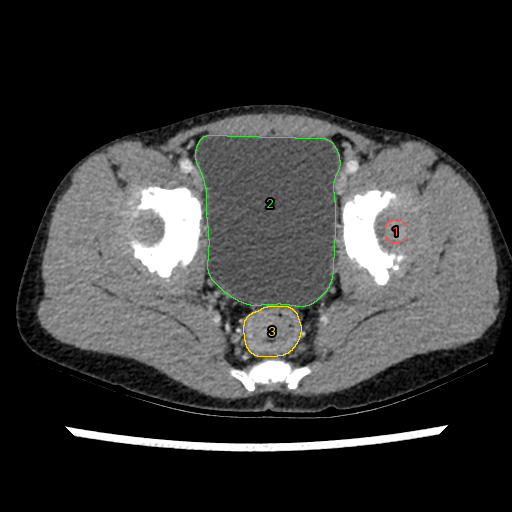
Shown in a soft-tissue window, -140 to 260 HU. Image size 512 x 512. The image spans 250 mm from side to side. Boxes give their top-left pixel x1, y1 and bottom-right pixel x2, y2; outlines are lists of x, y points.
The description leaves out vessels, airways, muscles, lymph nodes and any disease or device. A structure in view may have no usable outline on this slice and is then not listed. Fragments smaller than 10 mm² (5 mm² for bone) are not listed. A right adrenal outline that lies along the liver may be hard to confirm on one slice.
Transverse CT slice, 8-year-old male, with intravenous contrast.
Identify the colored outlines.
1: left femoral head
2: urinary bladder
3: rectum
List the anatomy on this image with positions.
| Organ or tissue | Where |
|---|---|
| Urinary bladder | outline [206, 135, 325, 138, 337, 149, 340, 165, 333, 183, 333, 273, 329, 287, 313, 303, 305, 306, 279, 303, 250, 305, 231, 297, 211, 279, 207, 269, 206, 189, 195, 159, 196, 146] |
| Rectum | outline [267, 306, 288, 306, 292, 308, 297, 313, 301, 325, 301, 332, 297, 343, 292, 350, 283, 355, 257, 356, 251, 353, 245, 344, 243, 333, 244, 320, 252, 312] |
| Left femoral head | x1=385 y1=219 x2=407 y2=242 |
| Other bones | outline [150, 187, 186, 188, 200, 204, 199, 235, 193, 257, 185, 265, 180, 260, 167, 277, 162, 277, 156, 271, 151, 272, 140, 259, 134, 256, 132, 246, 132, 242, 137, 242, 143, 246, 152, 247, 161, 241, 165, 233, 165, 222, 158, 213, 151, 208, 138, 208, 141, 203, 141, 191]; outline [269, 360, 281, 361, 287, 364, 292, 371, 305, 367, 310, 371, 298, 381, 297, 385, 294, 388, 288, 387, 288, 384, 285, 380, 273, 382, 269, 379, 267, 383, 255, 382, 254, 388, 251, 391, 248, 390, 242, 382, 231, 373, 232, 370, 236, 370, 248, 374, 255, 366]; outline [371, 190, 377, 190, 381, 195, 386, 191, 395, 195, 377, 213, 373, 223, 375, 237, 380, 249, 388, 255, 402, 256, 399, 261, 395, 258, 393, 260, 393, 264, 398, 267, 396, 270, 391, 267, 387, 269, 389, 277, 384, 284, 378, 284, 366, 268, 361, 266, 354, 258, 350, 258, 343, 239, 344, 206, 347, 202, 352, 201, 357, 194, 362, 196] |
| Skin surface | outline [253, 104, 304, 106, 411, 134, 435, 145, 469, 172, 485, 194, 510, 242, 511, 252, 510, 301, 495, 342, 482, 359, 429, 385, 363, 407, 311, 413, 237, 413, 177, 405, 128, 391, 49, 361, 26, 344, 16, 317, 18, 289, 44, 211, 66, 174, 88, 154, 123, 136, 219, 109] |